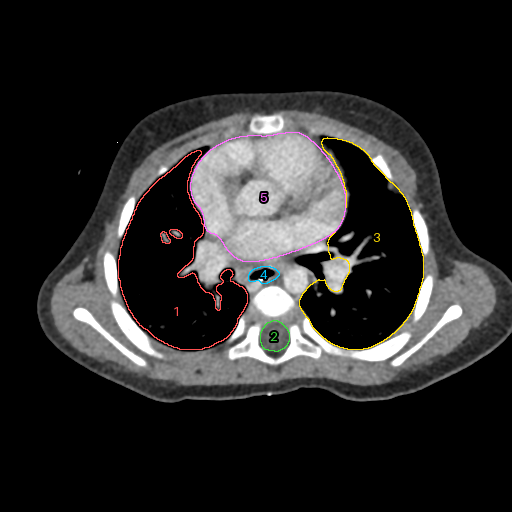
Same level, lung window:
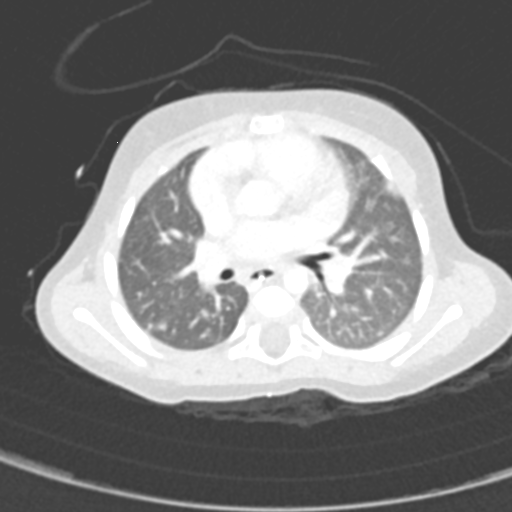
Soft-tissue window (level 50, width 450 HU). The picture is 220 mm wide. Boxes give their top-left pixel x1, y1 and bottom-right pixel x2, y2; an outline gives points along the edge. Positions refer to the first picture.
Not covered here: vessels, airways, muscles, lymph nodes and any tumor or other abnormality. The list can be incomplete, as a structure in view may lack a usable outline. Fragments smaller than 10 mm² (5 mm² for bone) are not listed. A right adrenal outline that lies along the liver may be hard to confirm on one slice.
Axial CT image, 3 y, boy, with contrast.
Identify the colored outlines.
1: right lung
2: vertebral canal
3: left lung
4: esophagus
5: heart
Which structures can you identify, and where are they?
[{"structure": "vertebral canal", "location": ["outline [272, 320, 277, 320, 281, 322, 289, 332, 289, 341, 287, 345, 278, 351, 264, 349, 260, 342, 260, 332, 262, 328, 267, 322]"]},
{"structure": "right lung", "location": ["outline [196, 150, 201, 154, 191, 168, 187, 191, 201, 218, 203, 233, 194, 242, 192, 260, 177, 275, 183, 277, 194, 273, 200, 286, 213, 295, 218, 310, 221, 296, 216, 286, 223, 281, 221, 273, 230, 269, 233, 274, 230, 280, 245, 289, 247, 303, 226, 338, 202, 349, 179, 349, 154, 337, 133, 317, 120, 287, 118, 259, 126, 229, 140, 199, 159, 178]"], "area": "area 25.3 cm²"},
{"structure": "left lung", "location": ["outline [327, 137, 359, 146, 399, 189, 411, 211, 423, 255, 423, 278, 411, 313, 389, 337, 363, 349, 347, 349, 327, 341, 312, 327, 299, 306, 299, 299, 310, 284, 324, 279, 329, 288, 337, 291, 349, 271, 345, 259, 331, 259, 328, 252, 328, 239, 344, 215, 346, 191, 338, 168, 322, 147, 321, 141]"], "area": "area 28.6 cm²"},
{"structure": "heart", "location": ["outline [285, 132, 299, 132, 307, 136, 329, 159, 343, 185, 344, 216, 334, 232, 315, 243, 269, 259, 242, 261, 234, 257, 215, 234, 206, 230, 202, 212, 191, 195, 191, 177, 201, 158, 228, 139]"], "area": "area 28.5 cm²"},
{"structure": "esophagus", "location": ["x1=248 y1=266 x2=279 y2=283"]},
{"structure": "bone", "location": ["outline [77, 308, 83, 308, 88, 311, 106, 332, 126, 349, 141, 358, 145, 362, 145, 364, 137, 364, 118, 349, 94, 327, 87, 322, 77, 319, 73, 314, 74, 310]", "x1=104 y1=253 x2=116 y2=294", "outline [113, 302, 117, 303, 123, 308, 132, 321, 146, 336, 149, 346, 160, 356, 150, 354, 142, 350, 129, 339, 116, 321, 112, 311]", "x1=118 y1=198 x2=134 y2=235", "outline [305, 318, 307, 318, 312, 329, 321, 338, 340, 350, 341, 353, 328, 352, 321, 348, 320, 354, 317, 358, 299, 354, 278, 363, 269, 363, 246, 355, 232, 359, 229, 357, 230, 349, 241, 343, 246, 338, 248, 330, 256, 325, 259, 326, 257, 340, 258, 346, 268, 357, 275, 361, 286, 352, 290, 345, 290, 328, 294, 325, 297, 326, 300, 335, 305, 340, 313, 346, 320, 348, 321, 346, 304, 331, 303, 321]", "x1=232 y1=319 x2=244 y2=338", "x1=251 y1=116 x2=283 y2=133", "outline [271, 286, 282, 289, 293, 301, 293, 305, 288, 310, 276, 316, 266, 315, 254, 303, 257, 294, 261, 290]", "outline [403, 333, 409, 334, 407, 341, 395, 353, 383, 360, 371, 361, 353, 357, 351, 355, 352, 352, 369, 350]", "x1=372 y1=155 x2=391 y2=177", "outline [453, 305, 458, 305, 461, 308, 461, 314, 458, 317, 446, 322, 400, 364, 392, 364, 392, 362, 396, 358, 419, 343, 434, 328, 448, 308]", "x1=414 y1=211 x2=428 y2=253", "x1=414 y1=276 x2=432 y2=319"]},
{"structure": "body surface (skin)", "location": ["outline [310, 90, 343, 92, 373, 100, 396, 112, 415, 129, 434, 160, 447, 213, 457, 234, 473, 251, 510, 274, 510, 339, 436, 383, 379, 400, 354, 400, 321, 390, 302, 389, 228, 400, 161, 401, 112, 382, 63, 353, 49, 339, 40, 323, 38, 297, 48, 275, 90, 216, 113, 160, 132, 129, 160, 108, 199, 96]"]}]